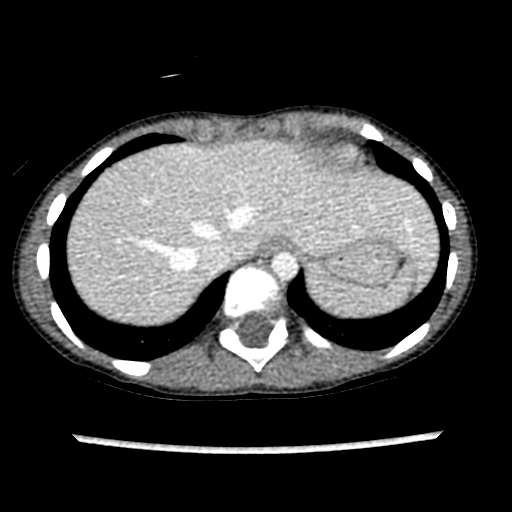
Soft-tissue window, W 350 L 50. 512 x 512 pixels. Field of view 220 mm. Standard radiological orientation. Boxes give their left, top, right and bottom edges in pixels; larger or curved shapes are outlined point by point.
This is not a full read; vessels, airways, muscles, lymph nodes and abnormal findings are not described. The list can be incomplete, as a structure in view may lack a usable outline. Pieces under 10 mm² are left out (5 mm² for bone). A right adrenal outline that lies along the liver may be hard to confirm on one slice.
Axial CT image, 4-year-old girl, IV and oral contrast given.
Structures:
- Right lung: outline (90, 178) (75, 204) (65, 230) (64, 263) (67, 278) (80, 303) (102, 322) (140, 332) (150, 338) (154, 333) (160, 332) (154, 338) (156, 349) (149, 357) (121, 357) (84, 339) (68, 320) (54, 291) (50, 270) (54, 227) (67, 202); left=114, top=150, right=127, bottom=158; left=147, top=137, right=163, bottom=144; outline (216, 282) (220, 282) (222, 285) (221, 298) (213, 313) (201, 327) (194, 333) (186, 334) (181, 331) (171, 331) (170, 329) (177, 325) (190, 313) (199, 302) (203, 294)
- Liver: outline (254, 139) (293, 142) (306, 149) (322, 166) (335, 172) (347, 173) (372, 165) (412, 185) (431, 212) (439, 242) (434, 272) (420, 292) (415, 296) (417, 272) (413, 255) (409, 252) (402, 256) (388, 240) (355, 241) (340, 245) (324, 255) (315, 255) (291, 236) (276, 234) (266, 237) (249, 260) (215, 275) (180, 314) (167, 322) (131, 323) (92, 310) (72, 280) (66, 244) (74, 213) (99, 176) (110, 166) (158, 146) (173, 143) (228, 144)
- Vertebral canal: left=237, top=315, right=272, bottom=345
- Esophagus: left=260, top=236, right=290, bottom=257
- Left lung: outline (296, 280) (299, 280) (301, 282) (306, 296) (318, 313) (317, 316) (311, 317) (300, 313) (290, 304) (288, 300) (288, 291) (290, 286); outline (442, 265) (444, 279) (437, 303) (426, 319) (416, 328) (400, 339) (381, 347) (362, 345) (351, 336) (352, 324) (383, 318) (403, 309) (414, 301) (429, 286); outline (376, 145) (380, 145) (387, 148) (405, 160) (426, 183) (431, 190) (439, 207) (442, 222) (441, 224) (429, 201) (419, 188) (408, 179) (388, 169) (380, 161) (375, 149)
- Spleen: outline (406, 256) (410, 256) (414, 262) (415, 282) (412, 294) (407, 302) (381, 315) (337, 318) (320, 309) (306, 292) (304, 266) (310, 262) (322, 262) (332, 274) (343, 280) (360, 284) (382, 284) (394, 276)
- Heart: left=322, top=142, right=363, bottom=170
- Stomach: left=327, top=242, right=399, bottom=282
- Bone: left=36, top=244, right=49, bottom=278; left=47, top=194, right=65, bottom=224; outline (52, 303) (55, 303) (59, 308) (72, 333) (80, 342) (82, 346) (81, 347) (73, 342) (57, 324) (51, 312); left=82, top=148, right=111, bottom=175; left=113, top=360, right=149, bottom=375; outline (281, 319) (284, 321) (285, 329) (287, 332) (287, 335) (284, 339) (285, 342) (264, 363) (259, 371) (257, 371) (246, 359) (225, 347) (220, 341) (221, 332) (226, 329) (230, 329) (236, 334) (239, 342) (244, 347) (257, 349) (265, 348) (269, 343) (268, 339) (271, 332) (276, 323); left=225, top=267, right=275, bottom=316; left=305, top=330, right=329, bottom=347; left=361, top=124, right=382, bottom=140; outline (424, 324) (427, 324) (428, 328) (424, 336) (419, 341) (398, 354) (387, 357) (387, 355) (402, 340); left=413, top=158, right=432, bottom=180; left=443, top=202, right=456, bottom=229; left=447, top=252, right=457, bottom=287
- Body surface (skin): outline (299, 105) (338, 106) (378, 120) (430, 157) (463, 199) (476, 240) (475, 276) (458, 315) (429, 349) (395, 369) (309, 395) (193, 400) (125, 383) (78, 365) (58, 353) (35, 331) (22, 313) (14, 293) (14, 249) (33, 203) (63, 168) (114, 132) (162, 114) (178, 111) (251, 114)